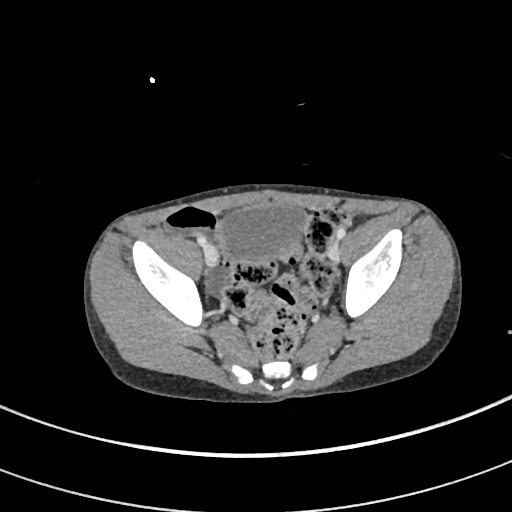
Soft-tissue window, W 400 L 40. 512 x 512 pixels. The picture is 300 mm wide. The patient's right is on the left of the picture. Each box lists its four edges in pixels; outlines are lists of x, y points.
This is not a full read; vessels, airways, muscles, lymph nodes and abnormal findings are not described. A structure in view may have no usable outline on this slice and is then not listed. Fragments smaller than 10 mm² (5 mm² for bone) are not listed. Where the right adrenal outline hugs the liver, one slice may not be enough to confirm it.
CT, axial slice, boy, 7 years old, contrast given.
Anatomy:
| Organ or tissue | Where |
|---|---|
| Small intestine | outline (186, 205) (203, 208) (214, 214) (218, 221) (217, 237) (224, 256) (223, 266) (227, 270) (227, 281) (220, 288) (220, 293) (216, 297) (207, 290) (205, 285) (206, 272) (213, 268) (219, 259) (216, 248) (201, 234) (186, 237) (174, 236) (169, 234) (163, 226) (163, 220) (168, 214); left=342, top=204, right=360, bottom=215 |
| Large intestine | outline (327, 206) (344, 210) (351, 218) (346, 225) (335, 229) (326, 258) (335, 265) (336, 274) (329, 291) (318, 298) (316, 311) (299, 329) (282, 321) (253, 323) (236, 314) (221, 294) (221, 289) (229, 282) (229, 271) (224, 263) (227, 260) (268, 262) (289, 255) (301, 244) (306, 253) (304, 231) (308, 216) (314, 210) |
| Urinary bladder | outline (258, 204) (284, 204) (303, 209) (307, 216) (299, 242) (291, 252) (266, 261) (232, 260) (227, 257) (221, 245) (220, 221) (235, 210) |
| Rectum | outline (274, 322) (280, 322) (291, 326) (298, 335) (297, 345) (294, 351) (286, 357) (271, 360) (262, 359) (256, 354) (252, 345) (251, 337) (257, 328) |
| Skeleton | outline (137, 241) (143, 242) (168, 265) (193, 281) (202, 308) (201, 321) (198, 325) (192, 326) (175, 316) (142, 283) (133, 259) (133, 246); left=232, top=366, right=252, bottom=383; outline (278, 361) (287, 362) (289, 364) (290, 367) (288, 374) (281, 374) (277, 377) (273, 374) (269, 376) (266, 375) (263, 370) (263, 366) (267, 363); left=266, top=385, right=271, bottom=388; left=284, top=382, right=288, bottom=386; left=302, top=365, right=316, bottom=379; outline (394, 229) (401, 232) (401, 259) (395, 277) (389, 287) (369, 308) (357, 316) (351, 316) (345, 305) (349, 272) (360, 258) |
| Outer skin contour | outline (237, 184) (320, 186) (408, 198) (429, 208) (450, 233) (461, 268) (461, 307) (457, 326) (438, 357) (423, 371) (386, 385) (268, 405) (166, 398) (138, 391) (119, 380) (99, 354) (85, 314) (84, 274) (97, 239) (112, 221) (132, 210) |